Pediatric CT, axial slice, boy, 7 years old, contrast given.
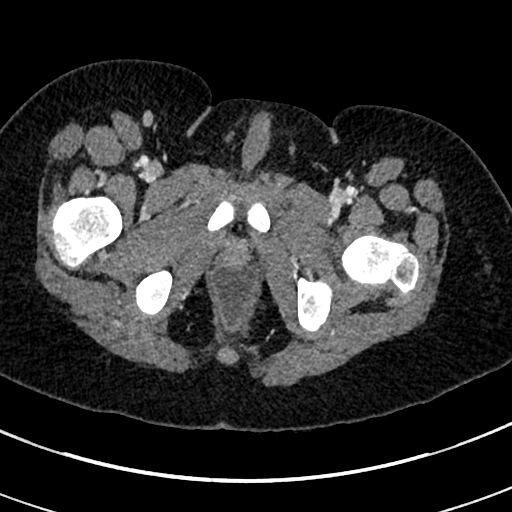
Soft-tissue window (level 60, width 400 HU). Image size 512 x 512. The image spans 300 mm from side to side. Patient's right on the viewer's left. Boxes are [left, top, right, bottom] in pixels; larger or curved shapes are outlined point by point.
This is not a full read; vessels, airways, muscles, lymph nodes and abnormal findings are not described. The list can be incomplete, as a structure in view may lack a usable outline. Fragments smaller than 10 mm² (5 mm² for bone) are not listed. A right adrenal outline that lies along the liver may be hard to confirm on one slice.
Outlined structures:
- Rectum: [210, 263, 259, 333]
- Prostate: [218, 236, 252, 262]
- Right proximal femur: outline 80,197 104,197 111,200 120,213 121,230 114,240 89,254 80,264 70,266 60,259 54,244 54,215 61,205
- Left proximal femur: outline 368,235 402,244 415,256 419,264 419,273 415,286 408,293 403,293 390,280 382,283 367,283 356,281 349,276 342,261 343,253 355,239
- Other bones: [136, 271, 172, 314]; [208, 201, 233, 230]; [248, 203, 270, 231]; [297, 278, 331, 331]
- Skin surface: outline 121,58 156,60 187,68 197,74 216,97 224,100 247,98 280,102 321,118 331,118 355,105 390,106 431,118 456,133 478,155 510,198 510,365 429,403 388,417 315,431 260,435 228,430 180,431 154,427 119,415 82,411 1,380 1,123 58,76 86,64